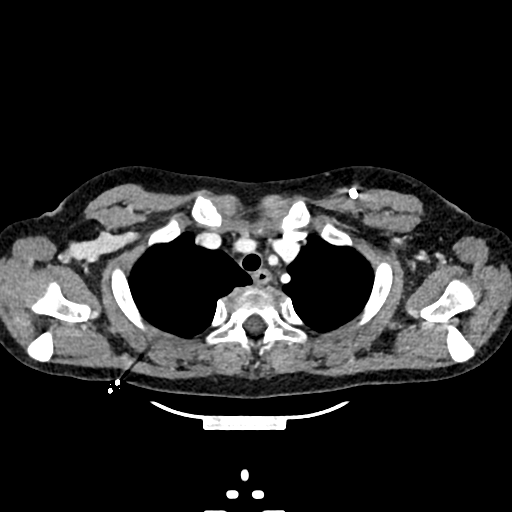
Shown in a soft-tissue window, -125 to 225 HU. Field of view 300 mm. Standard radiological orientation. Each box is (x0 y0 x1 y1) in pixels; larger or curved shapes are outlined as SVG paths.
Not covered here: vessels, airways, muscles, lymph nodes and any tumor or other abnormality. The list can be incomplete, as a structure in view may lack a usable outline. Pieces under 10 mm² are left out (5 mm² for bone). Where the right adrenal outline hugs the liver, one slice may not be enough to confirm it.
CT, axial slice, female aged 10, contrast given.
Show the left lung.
Outline M318 240L338 248H350L369 265L373 276L371 290L363 306L344 323L324 331L310 326L296 312L292 299L284 290L292 280L288 267L308 243Z.
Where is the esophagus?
At (251 269 271 285).
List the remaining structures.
Spinal canal: (244 315 264 336)
Right lung: outline M186 232L193 236L197 246L220 250L240 267L243 263L251 279L250 283L237 285L220 297L215 302L210 323L190 337L170 333L149 322L138 309L129 283L134 265L150 247L171 242Z
Skeleton: (28 332 52 361); outline M54 282L59 287L61 294L68 301L86 305L89 308L90 312L86 320L68 322L51 315L38 313L32 309V306L46 294L50 284Z; outline M116 270H119L125 277L131 298L139 315V320L142 327H139L129 319L122 311L114 297L112 290V275Z; outline M173 220L177 223L179 228V233L176 236L167 241H155L149 243L150 237L153 233L164 228Z; (192 196 221 226); outline M245 304L251 308L256 307L261 310L263 309V306H271L283 322L292 328L301 331L305 337L299 341L275 339L268 347H266L270 343L269 341L264 342L263 340L268 324L260 314L253 312L241 324L247 340V347H244L239 341H218L211 343L208 340V337L226 324L231 315Z; (212 300 225 325); (281 298 301 323); (282 201 309 229); (322 224 351 244); outline M382 263H386L391 269L392 281L390 289L380 308L367 321L361 323L365 313L366 305L368 303L374 286L376 270Z; outline M454 280L463 283L469 289L473 296L474 304L470 308L454 314L445 322H429L422 317L420 312L425 307L436 302L442 296L448 285Z; (447 326 473 361)
Outer skin contour: outline M124 166H150L190 175L249 182L293 179L344 166H377L406 174L426 184L476 220L510 235V338L481 364L446 379L395 385L366 384L329 393L265 399L159 393L119 378L89 381L29 367L1 349L0 345L1 228L47 212L91 178Z